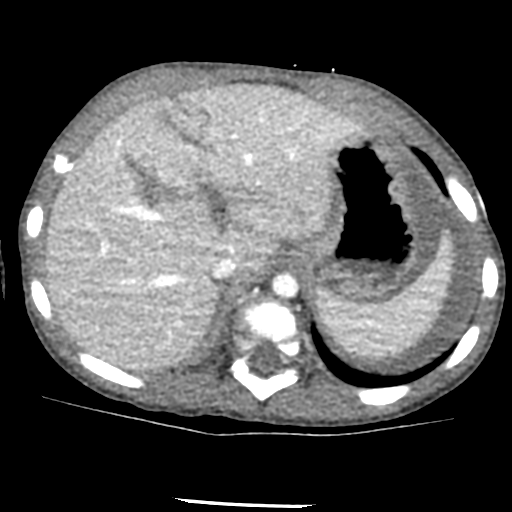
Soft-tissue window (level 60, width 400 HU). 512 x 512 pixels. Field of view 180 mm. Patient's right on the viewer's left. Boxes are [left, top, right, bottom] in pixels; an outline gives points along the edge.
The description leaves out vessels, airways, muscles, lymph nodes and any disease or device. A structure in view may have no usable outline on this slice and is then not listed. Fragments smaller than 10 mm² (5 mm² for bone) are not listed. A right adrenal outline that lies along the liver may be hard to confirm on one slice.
CT, axial slice, girl under 2 years old, contrast-enhanced.
Structures:
Liver at outline 246,82 272,83 288,88 340,114 362,130 340,139 331,151 331,214 314,234 279,244 264,269 229,280 217,296 201,339 184,358 152,369 129,369 109,363 75,340 50,296 47,239 60,189 98,133 126,110 177,92. Spinal canal: [253, 351, 276, 372]. Stomach: outline 363,133 368,134 398,168 411,200 418,232 415,262 409,276 395,294 378,302 354,299 317,280 310,272 313,254 335,211 331,172 333,152 343,140. Left lung: outline 315,333 327,351 334,358 349,369 354,370 356,372 360,372 362,374 366,374 368,376 378,376 380,378 396,378 399,376 406,376 427,366 432,366 419,376 408,381 404,381 402,383 395,383 392,385 356,385 345,381 341,377 339,377 326,364 317,347; [431, 169, 442, 187]. Spleen at outline 445,227 451,231 453,239 453,266 441,309 428,333 411,349 387,361 363,360 339,347 318,314 316,289 321,287 361,304 386,302 406,289 430,266. The bones are at [26, 206, 42, 237]; [31, 280, 51, 318]; [53, 154, 73, 173]; outline 80,354 92,355 118,368 123,372 139,379 142,385 138,387 130,387 106,379 85,367 80,360; outline 242,358 245,358 245,363 248,367 248,372 261,379 268,379 272,376 283,373 286,370 294,370 294,374 297,379 292,384 275,391 261,400 256,397 234,376 234,372 231,368 232,365 236,360; outline 264,302 275,302 289,310 294,318 295,323 295,332 291,336 281,339 278,342 274,341 270,337 258,334 251,329 250,324 245,319 246,310; [278, 341, 298, 355]; [358, 386, 408, 406]; [446, 326, 479, 367]; [447, 178, 476, 221]; [482, 258, 498, 297]. The skin surface is at outline 172,61 234,62 346,74 392,92 433,126 471,175 510,270 510,291 493,339 483,358 465,379 426,406 396,419 351,427 306,428 145,411 89,389 53,359 30,321 18,278 15,245 24,201 49,148 93,95 128,72.